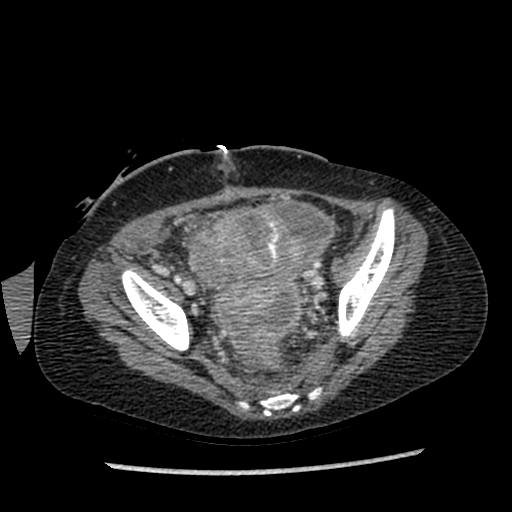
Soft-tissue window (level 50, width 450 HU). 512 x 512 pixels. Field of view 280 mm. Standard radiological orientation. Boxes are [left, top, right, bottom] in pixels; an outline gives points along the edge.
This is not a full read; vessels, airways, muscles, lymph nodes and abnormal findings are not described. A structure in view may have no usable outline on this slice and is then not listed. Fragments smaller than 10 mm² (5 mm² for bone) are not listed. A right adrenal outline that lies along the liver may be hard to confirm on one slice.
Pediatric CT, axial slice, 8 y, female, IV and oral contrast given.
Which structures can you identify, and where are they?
- Rectum: [253, 327, 282, 370]
- Bones: outline 127,270 136,273 155,290 181,308 188,326 189,341 186,349 179,350 172,347 140,317 124,288 122,276; [261, 394, 297, 408]; [294, 406, 299, 410]; [310, 388, 320, 399]; outline 387,209 392,211 394,221 393,248 388,267 358,322 359,325 349,335 342,334 338,323 339,295 343,287 365,261 376,236 382,214
- Skin surface: outline 252,145 298,148 340,164 384,174 409,184 432,201 465,237 485,279 487,315 482,335 472,353 448,374 384,407 326,427 266,439 221,439 185,433 76,400 58,390 44,375 33,354 15,338 1,299 1,284 21,272 44,272 61,244 77,227 84,205 134,167 182,150